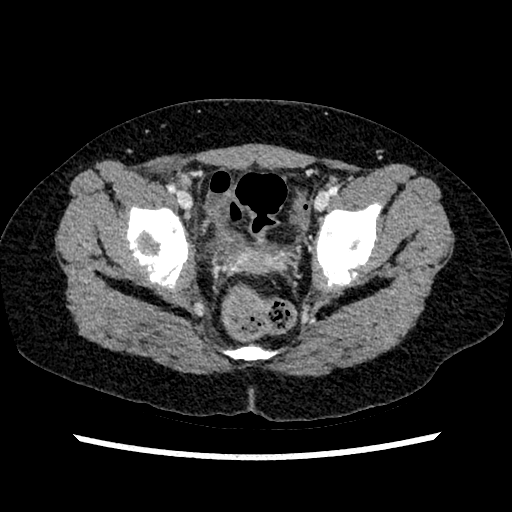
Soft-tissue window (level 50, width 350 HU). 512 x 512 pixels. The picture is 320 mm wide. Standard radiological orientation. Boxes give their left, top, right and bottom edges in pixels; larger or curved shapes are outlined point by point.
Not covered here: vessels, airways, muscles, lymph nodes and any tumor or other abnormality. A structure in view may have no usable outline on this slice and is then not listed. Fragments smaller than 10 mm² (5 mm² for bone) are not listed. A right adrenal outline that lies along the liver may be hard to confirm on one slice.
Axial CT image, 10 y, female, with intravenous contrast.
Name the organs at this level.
Small bowel, gonad, rectum, large bowel and uterus with cervix.
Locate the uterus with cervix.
At left=233, top=248, right=276, bottom=273; area 3.3 cm².
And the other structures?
- Small bowel: left=203, top=169, right=233, bottom=227; area 5.0 cm²
- Gonad: left=207, top=240, right=233, bottom=259; area 1.7 cm²
- Rectum: outline (237, 281) (249, 285) (264, 299) (278, 296) (290, 301) (297, 312) (297, 322) (294, 327) (283, 335) (267, 335) (251, 342) (241, 342) (232, 338) (221, 323) (220, 307) (225, 293); area 13.2 cm²
- Large bowel: outline (246, 170) (276, 172) (286, 180) (288, 185) (288, 196) (277, 215) (281, 223) (271, 228) (263, 238) (255, 238) (250, 235) (243, 217) (240, 222) (233, 223) (227, 215) (227, 206) (232, 190) (240, 175); left=289, top=188, right=311, bottom=231; area 15.0 cm²
- Bone: outline (133, 207) (151, 210) (166, 208) (177, 217) (181, 224) (187, 243) (187, 258) (181, 265) (172, 287) (170, 284) (162, 285) (151, 281) (148, 265) (146, 263) (142, 265) (130, 248) (127, 230) (130, 211); left=225, top=346, right=275, bottom=359; outline (375, 203) (380, 208) (376, 217) (375, 239) (367, 260) (347, 271) (351, 279) (348, 283) (328, 285) (329, 278) (324, 274) (317, 258) (317, 241) (326, 216) (336, 209) (354, 212) (364, 210)
- Body surface (skin): outline (211, 98) (291, 100) (337, 108) (390, 128) (433, 156) (471, 189) (510, 240) (510, 297) (498, 327) (483, 340) (453, 355) (425, 385) (399, 401) (346, 417) (303, 423) (278, 423) (248, 413) (210, 417) (170, 413) (77, 385) (28, 360) (16, 343) (1, 297) (1, 230) (36, 186) (100, 134) (158, 108)